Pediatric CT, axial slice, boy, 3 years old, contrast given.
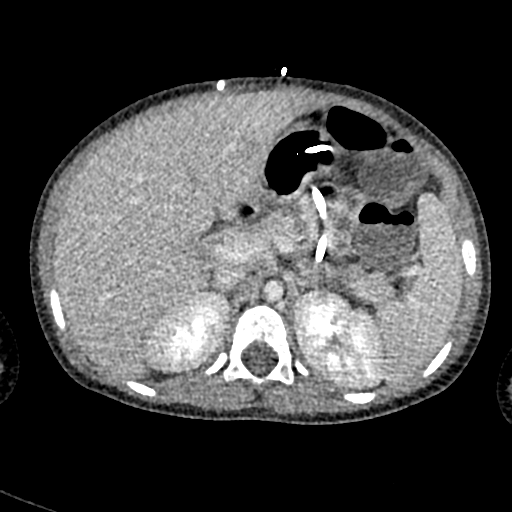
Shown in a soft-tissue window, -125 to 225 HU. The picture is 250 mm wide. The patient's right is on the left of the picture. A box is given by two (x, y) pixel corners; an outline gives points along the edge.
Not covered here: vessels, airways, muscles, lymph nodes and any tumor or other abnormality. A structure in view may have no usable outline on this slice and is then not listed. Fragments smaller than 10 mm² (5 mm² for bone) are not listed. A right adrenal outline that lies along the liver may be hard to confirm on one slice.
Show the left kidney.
Outline (317, 290) (339, 295) (353, 309) (363, 308) (373, 318) (383, 347) (383, 372) (380, 381) (373, 387) (353, 388) (334, 383) (319, 374) (306, 360) (296, 336) (295, 306) (301, 295).
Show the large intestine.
Outline (332, 104) (344, 104) (371, 116) (389, 133) (411, 142) (424, 160) (427, 178) (402, 206) (415, 216) (413, 248) (407, 260) (395, 269) (371, 267) (356, 251) (353, 228) (363, 201) (358, 182) (358, 168) (362, 161) (346, 153) (325, 129) (312, 124) (306, 117) (310, 112).
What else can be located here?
- Liver: outline (257, 91) (300, 94) (320, 98) (327, 103) (294, 118) (276, 135) (259, 160) (249, 193) (236, 197) (229, 204) (225, 218) (213, 222) (200, 235) (199, 240) (211, 250) (209, 281) (202, 289) (168, 307) (145, 334) (141, 356) (149, 373) (141, 377) (128, 376) (101, 366) (76, 338) (56, 284) (54, 239) (70, 187) (104, 146) (132, 126) (183, 106)
- Right kidney: outline (206, 292) (220, 294) (228, 305) (227, 327) (217, 347) (204, 361) (190, 369) (164, 371) (151, 366) (143, 353) (144, 342) (151, 328) (164, 313) (179, 302)
- Duodenum: (228, 197)-(259, 222)
- Spinal canal: (243, 342)-(276, 373)
- Stomach: outline (301, 126) (316, 127) (328, 135) (339, 150) (338, 165) (331, 173) (311, 179) (300, 194) (290, 201) (272, 203) (258, 197) (252, 190) (252, 183) (266, 152) (282, 134)
- Pancreas: (254, 211)-(300, 241); (339, 264)-(395, 301)
- Small intestine: outline (316, 180) (351, 186) (361, 194) (351, 221) (350, 249) (338, 261) (337, 278) (332, 283) (322, 283) (303, 276) (294, 262) (296, 251) (305, 239) (299, 211) (300, 199) (305, 189)
- Left adrenal gland: (298, 280)-(317, 287)
- Spleen: outline (426, 192) (441, 201) (455, 235) (461, 266) (459, 300) (447, 335) (437, 351) (403, 379) (388, 383) (384, 371) (385, 348) (376, 312) (383, 303) (402, 299) (423, 271) (418, 202)
- Skeleton: (51, 292)-(63, 326); (130, 382)-(153, 395); outline (257, 306) (270, 308) (281, 319) (285, 329) (285, 338) (290, 355) (290, 368) (293, 374) (293, 379) (289, 383) (269, 378) (268, 376) (277, 365) (279, 358) (277, 352) (262, 336) (252, 340) (240, 354) (241, 362) (245, 368) (251, 375) (260, 379) (260, 382) (254, 381) (250, 377) (226, 378) (224, 372) (229, 365) (228, 360) (216, 371) (208, 372) (208, 369) (221, 354) (228, 355) (230, 353) (240, 318) (247, 310); (296, 364)-(306, 374); (346, 394)-(372, 403); (426, 344)-(449, 373); (462, 241)-(475, 273)
- Outer skin contour: (1, 318)-(19, 399); outline (264, 74) (327, 80) (376, 94) (426, 126) (463, 169) (475, 193) (487, 233) (491, 262) (489, 308) (483, 332) (469, 362) (452, 383) (432, 397) (380, 417) (331, 425) (189, 419) (146, 411) (97, 393) (75, 381) (54, 356) (40, 326) (32, 297) (30, 235) (38, 202) (56, 167) (93, 128) (145, 96) (200, 80); (496, 356)-(510, 419)